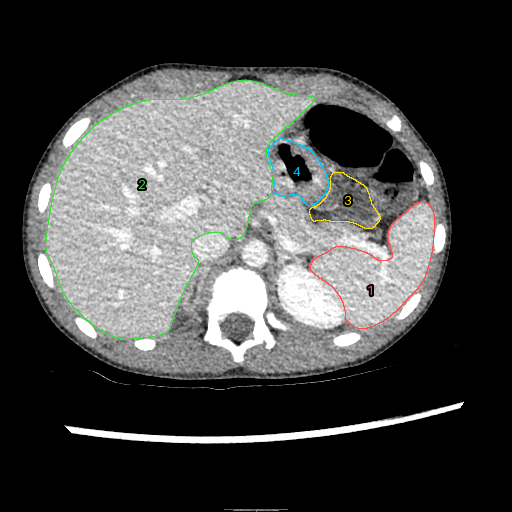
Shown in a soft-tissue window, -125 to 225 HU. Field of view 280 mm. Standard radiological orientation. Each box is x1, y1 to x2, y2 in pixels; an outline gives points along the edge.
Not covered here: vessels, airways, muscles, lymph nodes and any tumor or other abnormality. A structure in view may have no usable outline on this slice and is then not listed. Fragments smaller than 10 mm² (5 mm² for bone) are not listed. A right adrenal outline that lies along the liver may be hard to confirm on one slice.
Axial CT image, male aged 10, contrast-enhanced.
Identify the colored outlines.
1: spleen
2: liver
3: small bowel
4: stomach
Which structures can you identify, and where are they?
Vertebral canal: outline [232, 313, 244, 313, 248, 315, 252, 321, 252, 331, 248, 336, 243, 339, 236, 339, 226, 336, 221, 331, 220, 324, 226, 319, 229, 314]
Liver: outline [237, 80, 251, 80, 289, 94, 315, 98, 266, 148, 272, 176, 269, 197, 253, 204, 240, 238, 230, 239, 220, 232, 209, 232, 191, 242, 192, 253, 199, 260, 167, 332, 131, 339, 105, 333, 86, 320, 67, 300, 46, 253, 48, 217, 62, 165, 95, 124, 120, 108, 149, 99, 188, 98]
Spleen: outline [420, 201, 428, 203, 434, 214, 433, 246, 423, 281, 389, 317, 367, 328, 354, 327, 345, 319, 343, 303, 335, 290, 310, 270, 312, 260, 335, 246, 355, 248, 378, 260, 389, 259, 392, 253, 387, 234, 391, 224]
Stomach: outline [279, 138, 293, 141, 308, 148, 322, 165, 327, 176, 328, 187, 316, 203, 309, 206, 298, 195, 281, 196, 274, 193, 273, 170, 267, 152, 268, 148]
Pancreas: outline [274, 195, 279, 198, 297, 197, 305, 207, 307, 215, 312, 222, 348, 223, 362, 230, 359, 233, 344, 232, 338, 235, 333, 240, 333, 244, 320, 253, 315, 255, 304, 254, 311, 251, 312, 248, 298, 243, 281, 230, 278, 227, 278, 218, 274, 214, 263, 219, 256, 216, 263, 203]
Small bowel: outline [333, 172, 343, 172, 367, 188, 371, 203, 380, 216, 375, 226, 364, 228, 348, 221, 329, 221, 324, 219, 313, 221, 311, 219, 309, 209, 318, 204, 326, 196, 330, 187, 330, 176]
Large bowel: outline [320, 101, 354, 108, 393, 135, 415, 166, 416, 201, 399, 214, 381, 213, 370, 189, 362, 181, 328, 160, 307, 141, 300, 121, 308, 109]
Right adrenal: outline [202, 263, 206, 263, 209, 265, 209, 272, 196, 308, 190, 315, 187, 315, 182, 307, 184, 297, 191, 280, 200, 264]
Left adrenal: x1=276 y1=250 x2=292 y2=268
Left kidney: outline [292, 264, 298, 264, 305, 268, 334, 292, 343, 310, 343, 318, 339, 323, 329, 328, 312, 327, 298, 321, 286, 311, 278, 297, 277, 281, 282, 270]
Bone: x1=38 y1=183 x2=51 y2=211; outline [40, 254, 43, 254, 48, 260, 48, 263, 52, 271, 52, 286, 49, 286, 43, 280, 39, 272, 38, 257]; outline [84, 118, 87, 118, 89, 120, 87, 127, 72, 144, 65, 146, 63, 143, 63, 139, 67, 131, 77, 121]; x1=75 y1=317 x2=96 y2=337; x1=135 y1=339 x2=155 y2=350; outline [231, 269, 252, 272, 262, 280, 267, 298, 262, 316, 274, 341, 269, 348, 266, 347, 264, 340, 248, 347, 240, 362, 234, 360, 228, 349, 212, 344, 204, 338, 208, 329, 208, 307, 213, 297, 213, 285, 222, 273] with a hole [232, 311, 244, 312, 255, 320, 253, 340, 247, 340, 236, 346, 221, 337, 217, 321]; x1=267 y1=313 x2=285 y2=329; x1=334 y1=333 x2=359 y2=346; x1=387 y1=116 x2=400 y2=130; x1=397 y1=294 x2=420 y2=319; x1=420 y1=162 x2=434 y2=184; x1=434 y1=224 x2=445 y2=251
Body surface (skin): outline [165, 63, 307, 66, 337, 70, 382, 93, 420, 134, 439, 164, 447, 189, 451, 218, 449, 252, 437, 292, 424, 314, 380, 355, 349, 369, 295, 379, 158, 379, 122, 371, 100, 361, 68, 338, 46, 314, 28, 278, 22, 249, 24, 203, 34, 170, 59, 129, 85, 103, 130, 74]